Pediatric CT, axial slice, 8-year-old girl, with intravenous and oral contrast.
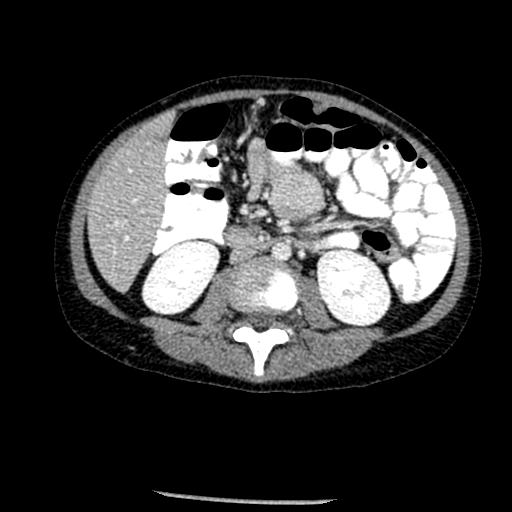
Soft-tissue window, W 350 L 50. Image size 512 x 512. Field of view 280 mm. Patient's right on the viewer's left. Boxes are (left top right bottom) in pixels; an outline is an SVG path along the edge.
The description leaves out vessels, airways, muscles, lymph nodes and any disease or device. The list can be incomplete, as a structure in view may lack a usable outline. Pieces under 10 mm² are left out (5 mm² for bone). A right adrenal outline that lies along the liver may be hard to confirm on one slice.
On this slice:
- Liver: outline M169 111L173 113L163 162L166 195L161 222L129 286L121 290L106 279L92 251L89 234L92 193L101 170L114 153L137 131Z
- Right kidney: outline M191 239L208 242L218 249L219 258L213 273L203 291L185 309L169 315L158 313L142 298V290L148 274L163 252L180 242Z
- Large intestine: outline M215 100L228 102L233 116L223 139L228 200V215L222 230L225 244L223 247L209 239L189 237L172 243L156 256L152 250L166 209V148L172 123L182 111Z; outline M369 222L382 224L388 227L397 237L400 246V254L394 261L387 264L380 263L365 251L362 241V229Z
- Duodenum: outline M234 226H267L273 232V241L269 246L264 249L244 250L240 248H233L228 244L226 232L228 229Z
- Small intestine: outline M289 94L331 102L392 128L412 142L436 169L453 211L456 244L444 277L419 302L405 304L396 298L387 270L402 256L403 248L397 234L386 224L364 221L358 228L357 248L341 246L306 252L294 243L293 234L284 229L263 203L248 202V145L264 131L278 102Z
- Left kidney: outline M334 249H348L362 254L373 261L382 272L389 288L390 301L383 315L374 323L365 326L347 323L335 317L324 303L318 287L317 266L320 258Z
- Bones: outline M241 327H249L258 334H262L269 329L274 328H291L293 333L288 334V338L284 342L275 343L271 347L263 362V372L257 375L255 373L254 368L255 360L248 343L245 341H237L233 336V333Z; outline M275 272H281L288 275L293 280L294 283L297 298L295 300V303L287 309L267 305L268 300L264 295H260L268 292V288H270L273 285L272 281L274 278L279 276Z
- Skin surface: outline M247 74L318 79L350 88L408 121L430 139L453 165L467 189L477 217L481 271L467 322L455 342L439 358L398 377L362 387L307 393H256L184 381L130 367L94 349L70 328L56 291L54 238L64 196L83 160L114 126L144 106L200 82Z